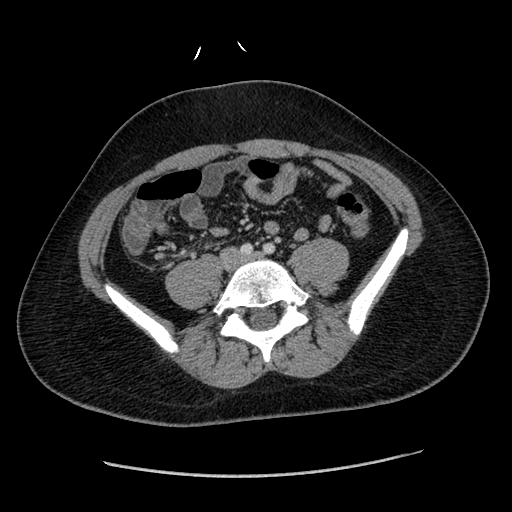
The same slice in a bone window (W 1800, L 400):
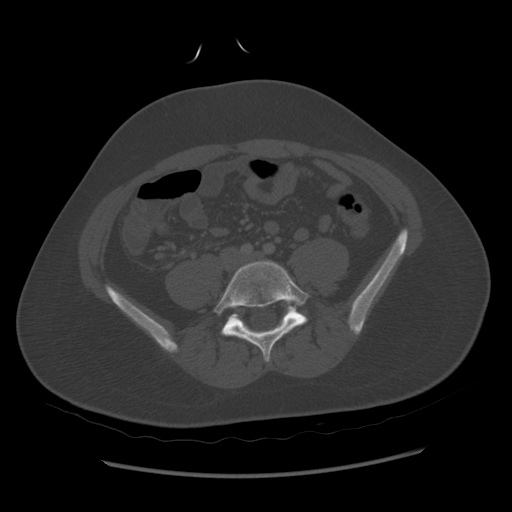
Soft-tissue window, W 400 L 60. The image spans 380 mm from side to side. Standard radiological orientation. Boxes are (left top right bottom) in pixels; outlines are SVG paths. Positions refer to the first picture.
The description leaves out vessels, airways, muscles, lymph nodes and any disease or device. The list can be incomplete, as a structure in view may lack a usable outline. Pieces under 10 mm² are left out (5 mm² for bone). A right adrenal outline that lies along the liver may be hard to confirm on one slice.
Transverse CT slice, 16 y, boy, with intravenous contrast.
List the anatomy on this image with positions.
Large intestine: outline M193 167L201 171L202 177L199 185L183 194L178 201L167 208L164 213L165 233L157 230L152 231L140 254L131 255L124 246L122 234L136 188L163 174Z; outline M345 190H351L357 193L362 196L367 203V222L369 226L367 232L362 236H357L341 218L337 211V200L341 193Z. Small intestine: outline M248 155L278 163L304 160L318 169L320 166L312 160L320 158L347 173L351 183L333 198L328 193L326 180L316 173L303 171L297 177L290 194L276 204H269L252 198L245 191L248 177L244 173L229 170L225 173L223 185L216 194L205 195L199 199L207 219L205 227L191 226L178 208L186 198L200 190L204 179V167L207 164L226 162Z; outline M324 214L329 215V224L324 232H320L318 229V223L320 217Z. Skeleton: outline M107 286L116 291L134 306L161 325L177 347L173 351H169L162 347L145 328L136 322L112 300L106 290Z; outline M257 261H270L282 267L292 281L308 295L304 302L298 304L294 300L289 302L277 300L263 306H229L225 307L220 313L216 312L214 309L236 271L248 263Z; outline M288 306L295 307L296 310L302 313L307 319L302 324L295 326L285 333L273 344L270 350L268 361L264 359L262 351L256 345L243 338L234 335H224L221 332L228 318L234 313L237 314L244 325L252 331L259 332L273 329L281 323L283 316L288 310Z; outline M403 230L407 231V240L404 252L399 257L389 272V275L373 297L365 314L362 327L360 331L356 333L350 329V324L348 321L352 304L380 268L396 239Z. The outer skin contour is at outline M246 80L288 82L331 98L416 160L442 184L470 221L487 260L489 293L473 343L461 362L430 388L405 399L360 409L200 427H163L111 417L65 400L42 384L32 372L22 353L16 328L22 291L52 226L102 148L130 117L149 104L177 92Z.